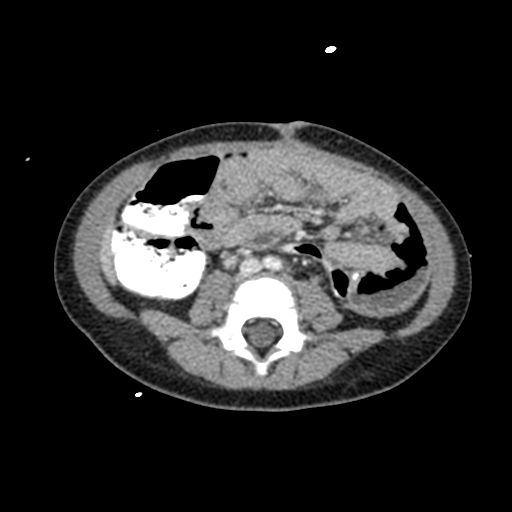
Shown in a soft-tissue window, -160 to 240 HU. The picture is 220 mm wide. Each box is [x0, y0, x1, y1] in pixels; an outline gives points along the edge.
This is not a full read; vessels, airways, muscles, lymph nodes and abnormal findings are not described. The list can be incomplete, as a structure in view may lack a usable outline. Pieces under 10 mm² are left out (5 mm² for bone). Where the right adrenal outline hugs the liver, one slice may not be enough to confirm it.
CT, axial slice, boy, 2 years old, contrast-enhanced.
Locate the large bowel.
Outline 236,149 246,149 249,155 223,159 208,195 188,209 185,232 197,239 211,262 193,292 182,299 168,301 137,295 121,287 111,260 110,237 113,227 121,220 122,207 144,177 167,159; outline 293,241 308,241 316,244 334,264 343,266 346,269 350,277 350,287 348,296 345,300 338,298 332,293 326,270 318,260 306,255 284,253 278,249 282,244.
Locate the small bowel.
Outline 268,146 292,147 377,176 404,194 421,224 431,253 428,284 408,310 391,317 376,318 355,313 348,307 352,276 343,264 334,262 324,250 320,233 337,215 341,206 338,201 328,205 303,200 286,202 270,189 258,193 239,209 242,216 254,212 284,213 297,217 303,223 292,234 261,250 235,245 208,251 192,232 186,231 190,208 210,195 222,161 234,157 246,159 253,148.
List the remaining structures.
Liver: outline 109,222 111,222 112,225 108,239 108,253 114,275 113,285 110,285 104,278 98,261 100,239 103,231
Bone: outline 260,279 279,281 289,290 293,300 292,307 297,315 298,331 305,336 298,351 291,350 286,355 272,360 263,374 257,371 252,360 226,349 220,337 212,333 226,324 229,307 235,302 234,297 238,288 249,280 with a hole 258,315 275,318 283,328 283,335 276,345 280,350 262,362 255,360 245,349 246,343 240,331 242,324 248,318
Body surface (skin): outline 234,121 310,122 349,134 408,169 438,197 455,220 470,259 468,306 448,342 403,382 362,399 307,409 242,411 207,407 161,393 131,378 112,364 67,315 56,290 54,253 62,223 85,187 116,161 162,138 207,124